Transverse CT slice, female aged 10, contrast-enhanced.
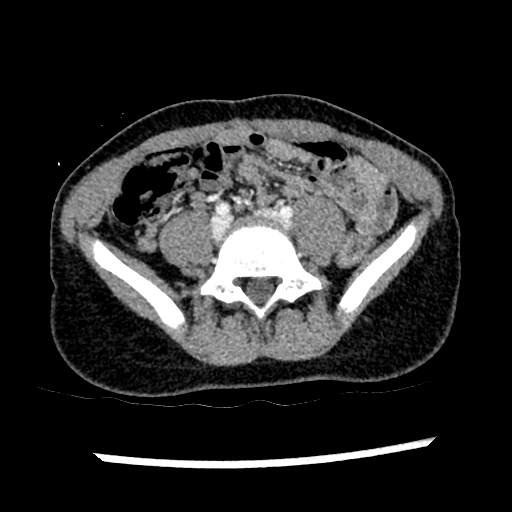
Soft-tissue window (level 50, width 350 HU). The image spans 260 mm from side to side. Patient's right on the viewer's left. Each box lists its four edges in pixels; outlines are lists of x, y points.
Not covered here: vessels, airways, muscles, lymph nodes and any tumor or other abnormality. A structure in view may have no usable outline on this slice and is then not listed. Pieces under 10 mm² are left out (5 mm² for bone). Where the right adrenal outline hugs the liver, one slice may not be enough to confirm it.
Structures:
Small bowel: outline (244, 125) (272, 136) (330, 139) (368, 161) (395, 188) (397, 208) (391, 227) (377, 237) (355, 230) (356, 221) (323, 191) (289, 200) (283, 190) (284, 179) (263, 167) (258, 169) (258, 174) (264, 189) (270, 195) (279, 196) (272, 203) (258, 207) (256, 188) (237, 169) (241, 157) (233, 161) (230, 169) (232, 186) (204, 191) (206, 205) (194, 208) (187, 189) (193, 186) (195, 191) (203, 191) (198, 179) (191, 179) (188, 174) (193, 165) (194, 149) (224, 130) with a hole (255, 147) (264, 147) (282, 161) (295, 157) (303, 159) (314, 171) (310, 175) (297, 176) (277, 170) (259, 156) (248, 153)
Large bowel: outline (173, 147) (187, 147) (190, 150) (191, 165) (186, 173) (190, 184) (175, 193) (165, 213) (159, 218) (155, 220) (144, 218) (133, 226) (120, 224) (110, 211) (110, 203) (124, 172) (142, 156); left=137, top=227, right=157, bottom=252; left=336, top=230, right=376, bottom=268
Bone: outline (97, 241) (122, 263) (162, 291) (181, 312) (183, 321) (176, 327) (168, 325) (162, 320) (155, 308) (137, 290) (114, 273) (102, 267) (94, 257) (93, 247); outline (255, 226) (277, 230) (284, 235) (292, 245) (302, 268) (321, 284) (319, 289) (306, 291) (293, 301) (278, 298) (265, 309) (261, 317) (241, 300) (226, 302) (212, 294) (201, 293) (201, 287) (215, 270) (215, 261) (226, 239) (243, 227) with a hole (263, 275) (276, 275) (282, 282) (265, 306) (259, 307) (232, 281) (238, 276); outline (410, 225) (415, 228) (414, 239) (411, 245) (370, 286) (359, 304) (351, 311) (346, 311) (340, 303) (347, 290) (356, 278)
Body surface (skin): outline (268, 94) (297, 94) (335, 104) (413, 144) (443, 169) (453, 191) (461, 247) (458, 302) (444, 343) (417, 369) (378, 383) (313, 381) (210, 390) (163, 398) (126, 396) (88, 383) (65, 363) (50, 330) (50, 219) (62, 184) (83, 160) (113, 135) (160, 108) (190, 100) (230, 100)